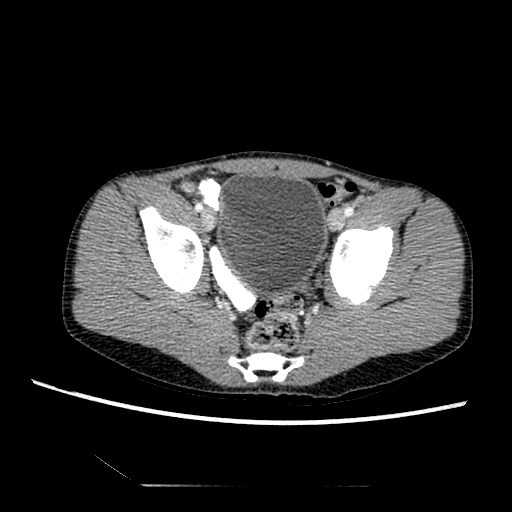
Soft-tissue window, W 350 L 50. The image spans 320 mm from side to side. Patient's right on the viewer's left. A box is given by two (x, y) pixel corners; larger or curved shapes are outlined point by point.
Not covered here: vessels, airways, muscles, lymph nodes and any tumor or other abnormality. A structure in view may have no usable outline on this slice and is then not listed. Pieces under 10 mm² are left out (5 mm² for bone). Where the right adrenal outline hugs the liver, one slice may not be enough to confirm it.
Transverse CT slice, male, 10 years old.
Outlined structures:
Small intestine: outline (191, 175) (214, 178) (220, 182) (217, 190) (218, 206) (216, 209) (205, 203) (199, 195) (189, 193) (181, 188) (180, 182) (184, 178); outline (214, 244) (216, 245) (230, 273) (256, 298) (255, 302) (251, 307) (243, 314) (240, 314) (237, 311) (214, 277) (209, 255) (210, 247). Urinary bladder: outline (246, 173) (274, 174) (306, 181) (316, 190) (324, 209) (326, 242) (315, 267) (298, 287) (272, 297) (254, 293) (236, 277) (218, 240) (222, 184) (235, 175). The rectum is at outline (287, 295) (296, 295) (303, 303) (296, 319) (297, 346) (291, 350) (251, 349) (244, 339) (243, 322) (246, 316) (260, 298) (272, 300). The large intestine is at outline (321, 180) (328, 180) (339, 184) (347, 180) (351, 180) (358, 185) (358, 189) (355, 193) (329, 206) (316, 186) (316, 182). Bones at outline (147, 207) (153, 207) (162, 219) (170, 223) (188, 227) (200, 241) (203, 252) (202, 269) (197, 283) (188, 292) (179, 292) (171, 288) (154, 267) (140, 215) (140, 211); outline (258, 353) (272, 353) (284, 358) (302, 357) (303, 362) (301, 365) (291, 369) (281, 381) (276, 381) (272, 378) (278, 372) (276, 369) (254, 369) (252, 373) (257, 377) (257, 379) (254, 381) (248, 381) (245, 379) (244, 374) (237, 367) (230, 365) (228, 362) (231, 357) (246, 361) (248, 357); outline (380, 226) (388, 227) (392, 231) (392, 250) (387, 267) (383, 277) (374, 286) (369, 287) (371, 290) (369, 297) (359, 304) (354, 304) (347, 297) (341, 296) (333, 284) (330, 274) (333, 251) (339, 236) (346, 230) (372, 230). Skin surface at outline (250, 150) (322, 158) (374, 176) (414, 184) (447, 204) (465, 228) (473, 263) (473, 316) (469, 333) (460, 347) (440, 361) (392, 383) (341, 397) (314, 399) (214, 394) (176, 387) (130, 371) (76, 341) (66, 329) (62, 314) (64, 263) (72, 228) (90, 197) (108, 181) (126, 172).